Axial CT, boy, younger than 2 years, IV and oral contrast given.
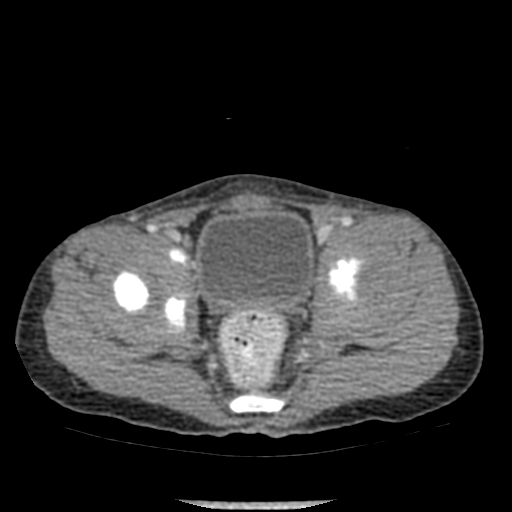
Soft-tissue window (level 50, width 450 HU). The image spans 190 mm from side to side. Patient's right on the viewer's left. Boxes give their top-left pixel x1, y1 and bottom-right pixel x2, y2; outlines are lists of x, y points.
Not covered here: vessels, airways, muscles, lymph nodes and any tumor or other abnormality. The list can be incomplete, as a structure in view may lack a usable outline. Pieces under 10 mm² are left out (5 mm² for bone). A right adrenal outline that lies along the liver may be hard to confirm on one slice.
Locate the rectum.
Outline [242, 308, 276, 310, 283, 314, 287, 323, 287, 336, 275, 375, 269, 386, 262, 390, 234, 387, 226, 377, 220, 357, 218, 326, 227, 314].
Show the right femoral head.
Outline [126, 272, 131, 273, 137, 277, 144, 284, 148, 293, 147, 302, 145, 305, 134, 311, 127, 311, 123, 309, 118, 304, 113, 291, 113, 284, 116, 278, 121, 273].
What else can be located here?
Urinary bladder: outline [266, 210, 293, 212, 306, 223, 313, 252, 309, 293, 294, 303, 208, 304, 199, 293, 195, 273, 196, 248, 206, 222, 220, 214]
Other bones: x1=165 y1=298 x2=184 y2=325; outline [250, 395, 280, 400, 283, 402, 283, 405, 277, 411, 260, 410, 237, 412, 230, 407, 231, 402, 236, 398, 240, 396]; x1=330 y1=259 x2=357 y2=293
Skin surface: outline [231, 174, 268, 175, 303, 182, 395, 206, 425, 222, 459, 264, 479, 311, 482, 357, 479, 370, 467, 389, 447, 405, 415, 419, 361, 423, 291, 437, 200, 437, 167, 433, 74, 411, 49, 397, 30, 375, 17, 340, 22, 299, 40, 262, 61, 241, 92, 222, 199, 182]